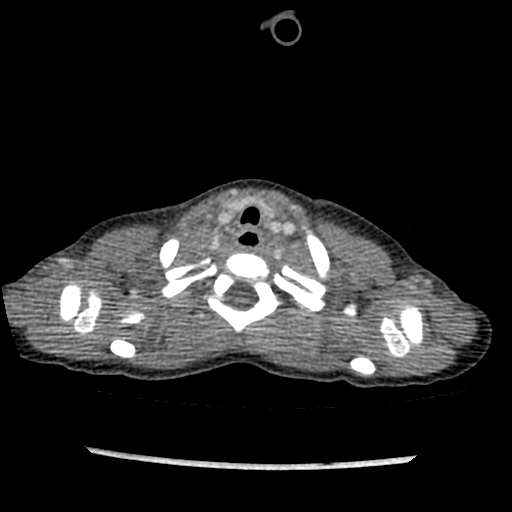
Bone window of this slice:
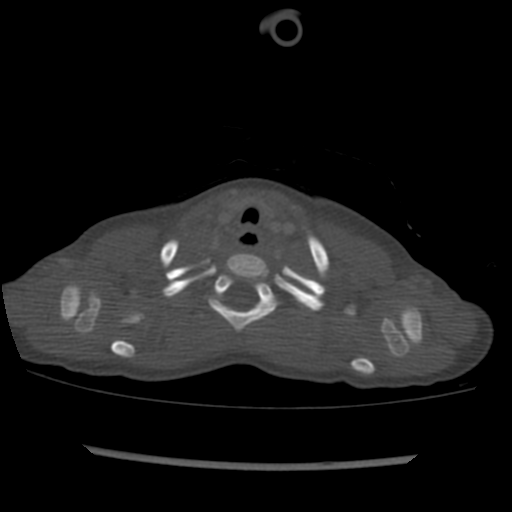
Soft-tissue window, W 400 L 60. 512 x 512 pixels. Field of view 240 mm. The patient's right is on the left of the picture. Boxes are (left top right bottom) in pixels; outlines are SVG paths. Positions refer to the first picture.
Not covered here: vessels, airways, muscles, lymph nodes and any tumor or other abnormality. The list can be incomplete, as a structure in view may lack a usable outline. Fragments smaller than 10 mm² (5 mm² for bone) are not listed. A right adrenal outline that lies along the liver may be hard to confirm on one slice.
Pediatric CT, axial slice, 2-year-old male, with intravenous and oral contrast.
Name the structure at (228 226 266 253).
Esophagus.
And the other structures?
Spinal canal: (226 280 257 311)
Bones: outline M67 286H75L79 289L80 303L77 309L78 314L85 311L90 306L88 298L92 293L97 298H99L101 302L100 307L94 320L95 324L90 331L81 332L75 330L74 323L78 317L77 315L67 320L61 316L60 300L62 292Z; (110 339 134 357); (123 314 143 323); (159 240 178 266); outline M213 264L216 267L215 273L211 275L205 274L201 277L194 279L182 290L171 297H167L164 295L162 290L170 283L165 274L172 268L180 266H189V268L179 278L181 279L191 276H199Z; outline M221 274H225L233 280L218 299L223 305L236 311H247L251 309L260 300L254 285L258 282H264L270 287L274 295L276 302L275 309L262 318L247 324L240 330H236L226 319L212 309L208 303L209 298L213 299L219 295L214 289V283Z; (226 253 268 278); outline M285 265L300 275L314 279L324 287V292L319 297L323 305L318 310L312 311L300 303L292 294L280 288L275 283L274 277L275 274H278L286 281L292 283L299 288L307 292L310 290L297 280L284 275L282 273V269Z; outline M309 237H313L318 240L327 252L329 263L323 275H321L318 272L312 259L307 243Z; (344 304 355 315); (350 357 375 374); outline M384 318H387L393 322L394 326L402 333V335L409 344V350L401 356L394 355L386 345L388 342L381 331V326Z; (401 308 422 344)
Skin surface: outline M242 179L268 180L329 200L385 231L416 261L484 314L490 327V340L484 354L469 369L444 381L418 386L370 388L283 377L248 365H229L167 380H139L91 375L41 364L22 353L1 300V292L9 283L104 220L179 202L220 184Z